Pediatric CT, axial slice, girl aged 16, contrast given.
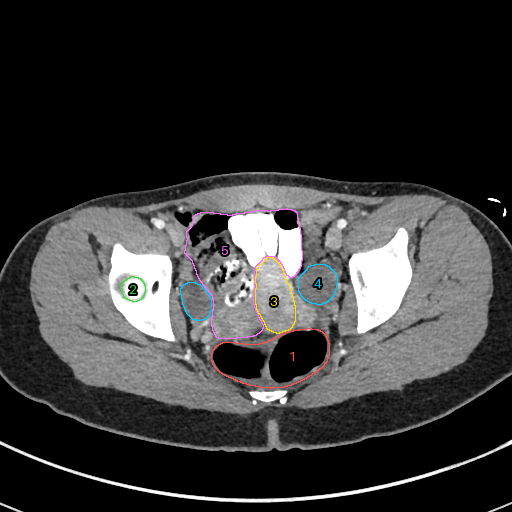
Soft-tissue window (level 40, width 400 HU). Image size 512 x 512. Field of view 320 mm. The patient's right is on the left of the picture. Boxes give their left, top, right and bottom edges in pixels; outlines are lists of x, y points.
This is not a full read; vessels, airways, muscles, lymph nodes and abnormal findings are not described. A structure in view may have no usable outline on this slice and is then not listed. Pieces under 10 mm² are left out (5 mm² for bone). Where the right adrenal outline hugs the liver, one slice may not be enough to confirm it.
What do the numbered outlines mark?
1: rectum
2: head of the right femur
3: uterus with cervix
4: gonads
5: small bowel
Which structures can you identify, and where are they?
[{"structure": "small bowel", "location": ["outline (286, 208) (297, 212) (302, 250) (300, 268) (289, 277) (275, 257) (264, 257) (255, 267) (253, 294) (262, 330) (247, 337) (216, 337) (211, 326) (212, 296) (184, 253) (186, 231) (194, 215) (200, 212) (231, 215)"]},
{"structure": "large bowel", "location": ["left=172, top=211, right=192, bottom=229", "outline (336, 205) (340, 205) (343, 208) (343, 212) (335, 219) (326, 223) (322, 228) (319, 240) (322, 256) (316, 263) (311, 263) (303, 268) (303, 239) (299, 219) (300, 211) (303, 209) (326, 209)"]},
{"structure": "rectum", "location": ["outline (306, 328) (318, 329) (326, 335) (329, 355) (321, 368) (291, 385) (271, 388) (249, 385) (222, 374) (212, 364) (212, 350) (222, 342) (258, 344) (285, 332)"]},
{"structure": "uterus with cervix", "location": ["left=255, top=257, right=295, bottom=333"]},
{"structure": "gonads", "location": ["left=180, top=282, right=211, bottom=320", "left=298, top=264, right=337, bottom=304"]},
{"structure": "head of the right femur", "location": ["left=120, top=276, right=145, bottom=301"]},
{"structure": "remaining bones", "location": ["outline (117, 243) (133, 254) (151, 253) (166, 255) (169, 258) (171, 284) (168, 310) (174, 336) (172, 341) (139, 330) (115, 306) (110, 291) (109, 274) (112, 252) with a hole (130, 275) (140, 277) (146, 285) (144, 297) (137, 302) (125, 299) (119, 289) (120, 283)", "left=250, top=390, right=286, bottom=403", "outline (400, 228) (406, 231) (408, 238) (407, 257) (412, 274) (410, 282) (396, 311) (385, 321) (360, 333) (357, 330) (357, 301) (351, 281) (349, 261) (356, 253) (384, 246)"]},
{"structure": "body surface (skin)", "location": ["outline (234, 172) (285, 172) (351, 182) (409, 182) (435, 188) (478, 209) (511, 242) (510, 378) (449, 415) (403, 433) (339, 447) (263, 453) (180, 449) (121, 437) (61, 415) (28, 399) (1, 379) (1, 264) (32, 227) (50, 216) (101, 196) (161, 188)"]}]